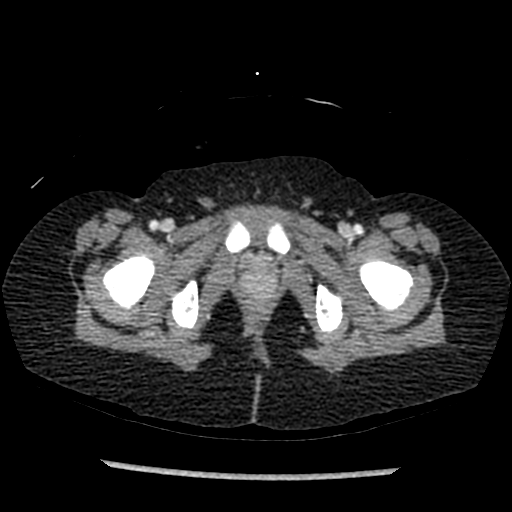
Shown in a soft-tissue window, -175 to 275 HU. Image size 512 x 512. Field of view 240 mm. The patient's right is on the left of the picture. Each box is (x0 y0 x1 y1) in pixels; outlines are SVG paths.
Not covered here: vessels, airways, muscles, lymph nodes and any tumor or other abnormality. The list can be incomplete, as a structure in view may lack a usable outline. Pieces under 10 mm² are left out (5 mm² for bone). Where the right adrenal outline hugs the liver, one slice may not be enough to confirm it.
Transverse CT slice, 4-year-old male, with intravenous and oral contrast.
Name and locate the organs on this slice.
- Rectum: (239 267 279 297)
- Prostate gland: (242 250 274 266)
- Upper right femur: (102 256 155 310)
- Upper left femur: (360 259 411 315)
- Remaining bones: (172 281 198 328); (225 222 249 252); (267 224 289 253); (316 285 342 332)
- Body surface (skin): outline M270 155H298L321 160L377 193H414L433 198L459 213L484 237L510 273V301L485 367L469 388L438 401L326 429L298 432L257 427L210 429L132 413L50 383L29 368L20 353L1 300V277L24 237L44 215L65 200L86 192L104 190L133 194L177 168Z